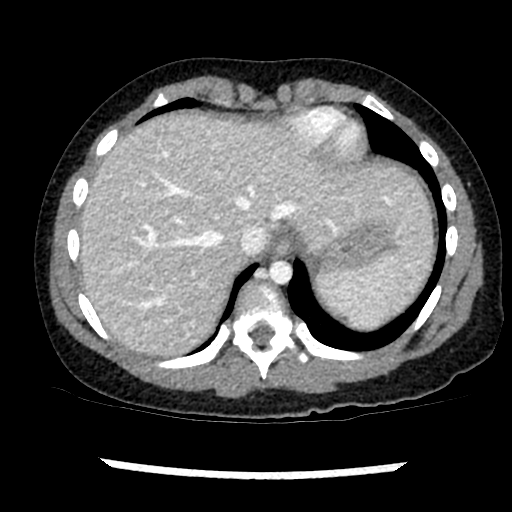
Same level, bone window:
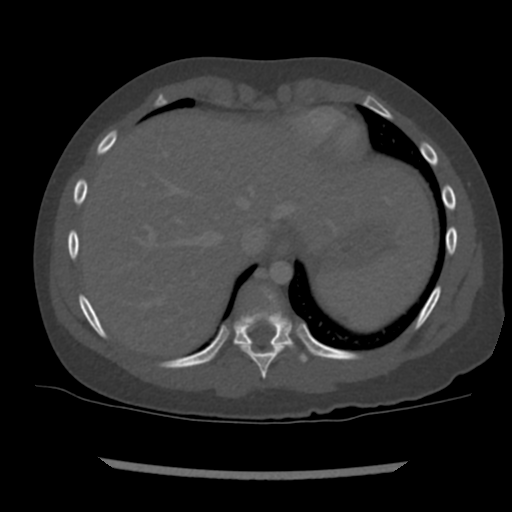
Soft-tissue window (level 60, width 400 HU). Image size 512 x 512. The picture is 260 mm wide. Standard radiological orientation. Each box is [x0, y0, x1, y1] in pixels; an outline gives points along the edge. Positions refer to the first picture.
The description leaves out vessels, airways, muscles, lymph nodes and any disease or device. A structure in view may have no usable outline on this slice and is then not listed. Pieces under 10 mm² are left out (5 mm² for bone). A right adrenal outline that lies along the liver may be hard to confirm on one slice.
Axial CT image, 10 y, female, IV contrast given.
Outlined structures:
[{"structure": "liver", "location": ["outline 179,113 198,114 242,125 271,123 301,156 320,166 346,170 379,163 413,177 427,198 433,234 431,266 415,296 400,312 391,313 391,298 403,245 403,231 393,223 367,221 332,239 318,255 311,255 289,222 253,222 243,228 239,240 239,249 247,261 234,271 215,324 200,343 172,356 146,354 124,345 104,323 86,290 81,249 84,210 96,175 110,152 140,126"]},
{"structure": "right lung", "location": ["[162, 98, 194, 110]", "outline 252,265 255,267 254,269 251,272 251,274 239,286 232,300 230,310 226,315 225,312 231,300 236,279"]},
{"structure": "spinal canal", "location": ["[251, 326, 272, 344]"]},
{"structure": "esophagus", "location": ["[270, 231, 298, 258]"]},
{"structure": "heart", "location": ["outline 317,105 341,106 360,117 367,143 367,151 361,161 345,168 329,167 302,154 289,139 279,123 280,114 293,106"]},
{"structure": "left lung", "location": ["outline 359,106 394,124 417,147 432,170 445,211 444,254 433,288 413,320 394,339 372,349 342,349 319,341 292,308 288,286 294,276 294,263 299,261 303,265 311,295 325,314 354,333 370,334 382,331 418,300 434,271 440,246 438,208 430,185 412,165 372,147 368,126 358,110"]},
{"structure": "spleen", "location": ["outline 397,249 400,253 389,297 390,316 383,324 369,330 354,328 334,315 322,303 315,287 315,278 318,274 354,271"]},
{"structure": "stomach", "location": ["outline 372,222 381,222 396,227 401,233 401,243 397,247 378,255 358,267 341,270 318,270 325,250 333,241 362,225"]},
{"structure": "bones", "location": ["[67, 229, 79, 260]", "[73, 178, 88, 206]", "outline 80,294 83,294 92,305 107,335 106,338 102,337 92,327 83,314 78,301 78,296", "[96, 130, 117, 155]", "[154, 94, 167, 105]", "outline 222,325 224,325 229,330 229,333 215,355 209,361 202,364 184,368 166,368 161,367 159,365 161,362 175,359 178,357 190,356 205,349 218,335", "outline 264,286 275,294 274,298 277,301 282,315 291,322 292,328 289,336 294,346 292,348 286,346 270,362 267,367 266,376 263,378 256,363 233,342 235,336 233,325 242,314 249,310 251,311 258,306 262,310 270,305 270,301 260,289 with a hole 260,319 264,319 275,330 275,334 269,341 272,347 270,350 264,352 254,351 251,348 252,341 247,335 247,332", "outline 301,323 305,324 310,335 321,344 338,350 351,352 357,354 360,357 357,359 350,360 337,360 322,358 312,354 295,331 297,325", "[299, 354, 307, 362]", "[363, 95, 392, 119]", "outline 437,286 440,286 441,291 436,304 424,322 418,328 415,329 414,326 421,310", "[420, 142, 438, 166]", "[442, 184, 456, 210]", "[446, 226, 458, 255]"]},
{"structure": "skin surface", "location": ["outline 206,57 246,60 337,58 358,62 404,83 449,121 470,149 485,178 500,228 502,318 495,343 484,360 442,389 419,399 284,419 226,419 149,409 101,395 70,373 46,331 34,275 36,227 50,178 78,129 118,89 164,64"]}]